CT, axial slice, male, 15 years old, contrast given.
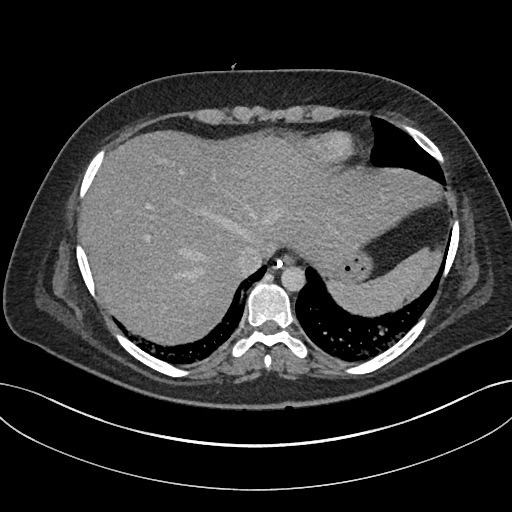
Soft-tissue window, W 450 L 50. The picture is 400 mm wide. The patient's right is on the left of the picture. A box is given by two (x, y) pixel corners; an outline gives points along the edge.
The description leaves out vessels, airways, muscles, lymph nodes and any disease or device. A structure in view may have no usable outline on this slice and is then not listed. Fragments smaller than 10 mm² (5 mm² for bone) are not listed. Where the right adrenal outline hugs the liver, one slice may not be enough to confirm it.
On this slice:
Spinal canal: (262, 320)-(277, 333). The right lung is at outline (236, 296) (238, 298) (237, 304) (242, 307) (241, 316) (237, 324) (232, 329) (229, 336) (226, 339) (220, 342) (214, 340) (212, 345) (207, 345) (205, 342) (203, 342) (201, 344) (201, 347) (203, 349) (206, 349) (204, 351) (199, 347) (196, 349) (196, 352) (194, 352) (191, 349) (184, 353) (178, 351) (178, 347) (193, 344) (203, 340) (220, 324) (228, 329) (231, 324) (225, 319) (225, 316); (253, 269)-(263, 278). The left lung is at outline (308, 270) (313, 271) (320, 279) (332, 301) (351, 316) (374, 320) (387, 314) (392, 317) (398, 313) (398, 316) (402, 314) (411, 316) (413, 321) (393, 330) (380, 321) (375, 326) (371, 340) (358, 350) (348, 343) (341, 349) (335, 347) (327, 351) (310, 338) (296, 314) (296, 301) (301, 290) (308, 283); outline (375, 118) (384, 120) (404, 132) (424, 150) (441, 169) (443, 182) (408, 167) (399, 165) (376, 165) (373, 163) (372, 150) (376, 136) (372, 120); outline (433, 283) (436, 286) (435, 292) (431, 300) (425, 306) (423, 306) (420, 302) (418, 302) (418, 300). Heart at (305, 130)-(354, 162). The esophagus is at (271, 257)-(286, 271). Liver: outline (271, 128) (292, 133) (316, 159) (325, 164) (410, 170) (439, 184) (443, 190) (442, 197) (412, 211) (385, 233) (350, 252) (330, 277) (292, 248) (278, 248) (238, 283) (223, 316) (195, 340) (162, 344) (128, 330) (98, 292) (84, 236) (86, 201) (106, 159) (126, 142) (159, 131) (179, 131) (205, 140) (222, 140); outline (438, 250) (442, 251) (442, 255) (437, 271) (423, 291) (410, 301) (424, 275) (430, 254). The spleen is at outline (423, 248) (428, 249) (428, 256) (417, 286) (404, 303) (387, 312) (377, 315) (355, 313) (338, 303) (328, 289) (328, 280) (347, 285) (359, 285) (375, 280). The stomach is at (334, 249)-(373, 283). Bones: outline (79, 246) (83, 250) (87, 259) (89, 270) (94, 284) (93, 294) (90, 292) (86, 285) (78, 264) (76, 251); outline (100, 152) (103, 152) (101, 163) (91, 183) (82, 196) (80, 194) (80, 191) (85, 173) (92, 160); outline (119, 335) (154, 358) (165, 362) (174, 368) (186, 373) (180, 376) (172, 376) (150, 367) (132, 355) (120, 343) (117, 337); outline (255, 331) (260, 332) (264, 335) (270, 335) (285, 331) (292, 338) (300, 341) (305, 347) (306, 354) (303, 357) (296, 355) (282, 341) (278, 341) (271, 345) (266, 345) (261, 341) (255, 341) (241, 355) (235, 356) (232, 353) (232, 351) (236, 344) (241, 340) (246, 340); (248, 283)-(292, 327); (264, 355)-(271, 366); outline (422, 320) (424, 320) (425, 322) (421, 331) (415, 339) (397, 356) (372, 371) (365, 373) (350, 373) (348, 371) (351, 368) (359, 366) (373, 359) (392, 347); outline (407, 127) (412, 128) (424, 135) (437, 148) (442, 158) (440, 160) (424, 149) (406, 128); outline (456, 222) (458, 225) (459, 233) (457, 248) (451, 265) (448, 271) (445, 273) (446, 259) (450, 248) (452, 230). The skin surface is at outline (230, 69) (364, 72) (404, 84) (440, 107) (469, 140) (510, 212) (510, 330) (378, 391) (334, 403) (280, 409) (217, 409) (157, 399) (89, 373) (18, 336) (2, 312) (1, 287) (30, 206) (68, 139) (101, 106) (135, 86) (176, 74).